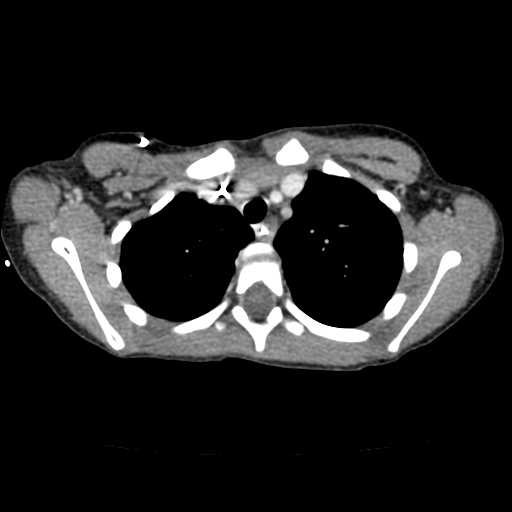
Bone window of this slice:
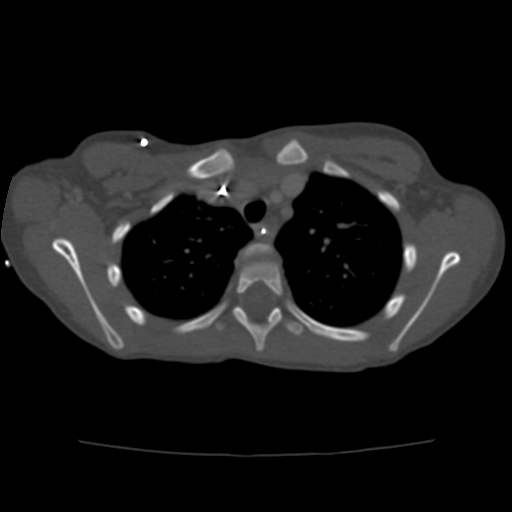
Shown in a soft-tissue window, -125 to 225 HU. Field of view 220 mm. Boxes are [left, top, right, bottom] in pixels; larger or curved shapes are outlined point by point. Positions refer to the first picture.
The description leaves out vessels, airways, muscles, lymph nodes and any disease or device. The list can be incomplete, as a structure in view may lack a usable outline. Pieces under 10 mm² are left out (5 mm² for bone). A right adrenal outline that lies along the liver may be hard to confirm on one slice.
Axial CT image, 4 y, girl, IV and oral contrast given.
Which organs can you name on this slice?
Right lung, spinal canal, esophagus and left lung.
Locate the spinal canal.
At [244, 284, 272, 316].
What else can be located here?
Right lung: outline 181,194 194,196 208,206 237,211 252,237 233,258 233,270 219,300 194,317 173,319 150,312 129,289 122,272 122,245 137,224 154,217
Esophagus: [253, 215, 277, 240]
Left lung: outline 313,169 363,184 395,214 401,226 403,266 397,287 380,313 356,327 327,325 302,311 290,295 276,251 278,228 290,215 291,202
Bones: outline 58,237 66,238 73,244 80,262 81,271 86,285 107,322 123,341 123,347 116,349 108,342 84,289 74,271 67,261 52,248 52,241; [106, 262, 120, 287]; [111, 221, 130, 243]; [124, 304, 145, 325]; [150, 191, 173, 213]; outline 224,302 226,303 225,307 208,326 185,333 179,333 175,331 174,329 177,326 207,314; outline 220,148 225,149 233,158 233,165 229,169 217,175 207,176 202,179 191,177 188,175 186,171 194,162 201,158 207,157; [215, 323, 223, 330]; outline 236,306 239,306 245,312 248,320 251,323 259,325 265,325 268,322 267,317 270,312 275,307 279,308 282,317 267,333 264,341 264,346 261,350 258,351 256,349 256,344 252,335 234,317 232,310; [236, 262, 281, 295]; [243, 243, 271, 256]; [276, 139, 308, 165]; outline 288,301 304,314 321,324 335,328 361,330 366,332 368,336 361,341 339,341 318,335 312,332 304,324 301,325 302,331 298,335 290,331 286,327 286,324 289,322 296,322 299,324 301,323 288,309 286,305; [323, 160, 349, 176]; [377, 190, 400, 210]; [384, 294, 405, 318]; outline 452,250 456,251 460,255 459,263 450,267 443,274 425,307 403,335 398,344 397,349 395,351 391,351 388,348 389,345 397,337 427,295 436,277 443,255 446,252; [404, 243, 417, 271]
Skin surface: outline 339,123 372,123 406,134 444,176 486,197 497,212 503,229 501,263 480,300 438,337 389,363 357,370 324,371 283,368 244,360 185,362 117,356 93,345 65,325 22,281 1,252 4,248 1,242 4,212 1,208 18,174 33,164 68,153 97,134 126,131 175,143 197,144 254,136 281,128